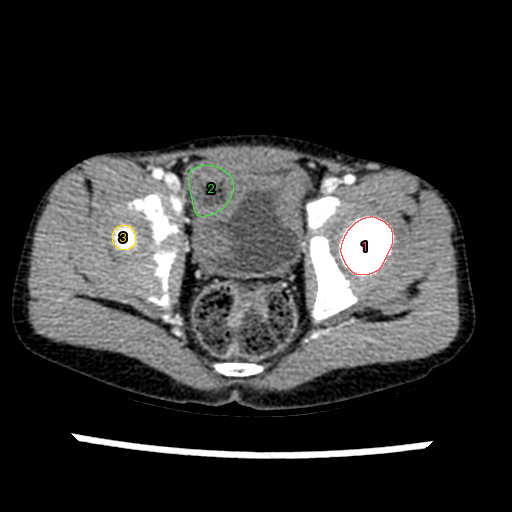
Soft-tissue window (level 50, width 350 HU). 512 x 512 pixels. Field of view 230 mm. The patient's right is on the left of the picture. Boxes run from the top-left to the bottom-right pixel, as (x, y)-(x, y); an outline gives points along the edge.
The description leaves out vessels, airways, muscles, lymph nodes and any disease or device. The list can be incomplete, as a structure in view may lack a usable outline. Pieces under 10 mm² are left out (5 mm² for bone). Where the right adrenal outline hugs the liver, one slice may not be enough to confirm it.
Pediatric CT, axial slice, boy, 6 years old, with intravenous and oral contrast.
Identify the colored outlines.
1: left femoral head
2: small intestine
3: right femoral head
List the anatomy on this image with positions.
Right femoral head: (112, 225)-(135, 249)
Small intestine: (188, 165)-(233, 216)
Rectum: outline (277, 280) (287, 286) (297, 310) (295, 331) (281, 350) (263, 359) (225, 359) (212, 355) (203, 347) (191, 319) (192, 306) (201, 291) (222, 281) (263, 283)
Urinary bladder: outline (276, 164) (291, 166) (297, 173) (286, 205) (300, 232) (299, 257) (283, 271) (257, 277) (243, 278) (210, 269) (202, 257) (217, 239) (219, 219) (238, 191) (246, 185) (235, 177) (233, 169)
Left femoral head: (340, 216)-(392, 274)
Other bones: outline (152, 194) (156, 195) (159, 198) (163, 214) (167, 217) (168, 223) (170, 225) (175, 225) (177, 228) (176, 232) (169, 233) (158, 243) (156, 243) (153, 237) (153, 222) (147, 218) (143, 210) (136, 209) (133, 204) (135, 200) (143, 200) (147, 196); (149, 294)-(168, 306); (154, 251)-(175, 291); (215, 363)-(262, 375); (307, 196)-(339, 229); outline (315, 236) (322, 236) (328, 241) (329, 253) (344, 278) (349, 282) (348, 287) (357, 299) (346, 308) (319, 320) (313, 315) (318, 284) (310, 255) (310, 241)
Skin surface: outline (234, 134) (276, 135) (314, 142) (396, 166) (435, 187) (449, 201) (459, 219) (473, 294) (474, 325) (460, 351) (426, 376) (405, 385) (348, 401) (279, 411) (208, 407) (152, 399) (90, 379) (32, 353) (14, 328) (12, 291) (30, 221) (54, 181) (74, 165) (99, 154) (146, 150) (197, 138)